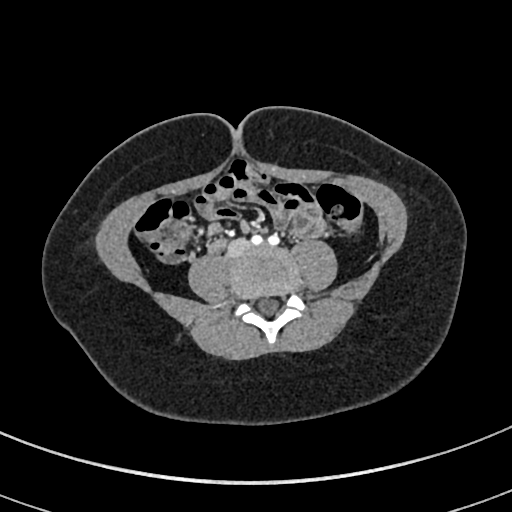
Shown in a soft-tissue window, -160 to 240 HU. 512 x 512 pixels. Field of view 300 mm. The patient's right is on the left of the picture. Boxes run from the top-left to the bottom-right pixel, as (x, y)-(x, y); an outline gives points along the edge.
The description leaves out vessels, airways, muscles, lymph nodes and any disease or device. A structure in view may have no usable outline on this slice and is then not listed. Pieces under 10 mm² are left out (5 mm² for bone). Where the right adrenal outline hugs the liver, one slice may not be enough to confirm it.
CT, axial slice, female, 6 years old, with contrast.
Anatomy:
Small intestine: outline (235, 157) (249, 160) (267, 174) (271, 178) (266, 186) (268, 190) (279, 181) (304, 184) (323, 216) (327, 227) (324, 234) (318, 238) (294, 237) (274, 227) (270, 213) (263, 205) (230, 199) (218, 201) (213, 207) (231, 207) (242, 215) (239, 220) (222, 218) (207, 221) (202, 218) (192, 204) (193, 197) (207, 183) (217, 179). Large intestine at outline (166, 196) (183, 199) (187, 201) (191, 208) (188, 223) (192, 229) (192, 236) (185, 246) (187, 259) (177, 264) (162, 263) (140, 242) (133, 230) (134, 223) (142, 211) (152, 201); (314, 182)-(363, 235). The bones are at outline (293, 295) (300, 299) (304, 307) (298, 311) (300, 313) (299, 316) (287, 321) (278, 329) (275, 335) (275, 340) (271, 343) (268, 340) (265, 332) (260, 327) (253, 323) (245, 322) (243, 320) (242, 317) (247, 313) (246, 312) (241, 313) (239, 315) (236, 314) (238, 308) (242, 304) (245, 304) (249, 308) (246, 312) (247, 313) (251, 312) (259, 316) (266, 322) (273, 322) (287, 308) (295, 308) (287, 304) (288, 300). Skin surface at outline (267, 106) (306, 108) (345, 120) (420, 161) (447, 184) (459, 204) (466, 228) (463, 276) (451, 326) (440, 349) (411, 382) (394, 394) (363, 407) (272, 425) (194, 423) (150, 413) (110, 386) (50, 310) (41, 275) (46, 239) (59, 213) (90, 170) (135, 133) (184, 114) (213, 114) (236, 121).